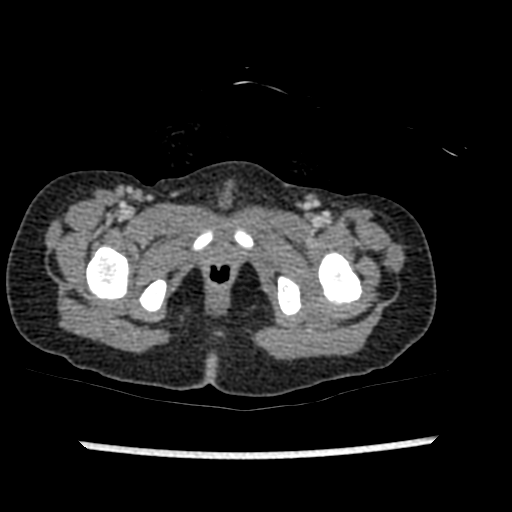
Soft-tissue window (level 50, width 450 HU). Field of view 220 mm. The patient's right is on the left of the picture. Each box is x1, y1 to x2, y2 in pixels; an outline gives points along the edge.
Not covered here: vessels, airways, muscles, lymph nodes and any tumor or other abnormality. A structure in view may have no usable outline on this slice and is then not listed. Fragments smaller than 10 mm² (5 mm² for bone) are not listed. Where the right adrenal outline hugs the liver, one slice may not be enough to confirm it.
CT, axial slice, female under 2 years old, IV and oral contrast given.
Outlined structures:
Rectum: x1=205 y1=260 x2=233 y2=288; 1.3 cm²
Right proximal femur: x1=87 y1=248 x2=125 y2=297; 2.9 cm²
Left proximal femur: x1=319 y1=254 x2=359 y2=301; 2.7 cm²
Other bones: x1=139 y1=279 x2=166 y2=311; x1=193 y1=232 x2=211 y2=249; x1=235 y1=231 x2=253 y2=247; x1=277 y1=277 x2=300 y2=315
Skin surface: outline [230, 160, 256, 164, 291, 185, 323, 189, 339, 195, 373, 194, 404, 208, 425, 237, 435, 274, 435, 307, 423, 334, 392, 362, 370, 373, 275, 397, 240, 397, 222, 393, 210, 384, 193, 391, 174, 391, 115, 381, 39, 349, 18, 330, 1, 292, 1, 273, 30, 203, 47, 184, 72, 172, 113, 170, 136, 176, 142, 184, 152, 187, 169, 174, 174, 178, 184, 177, 198, 166]